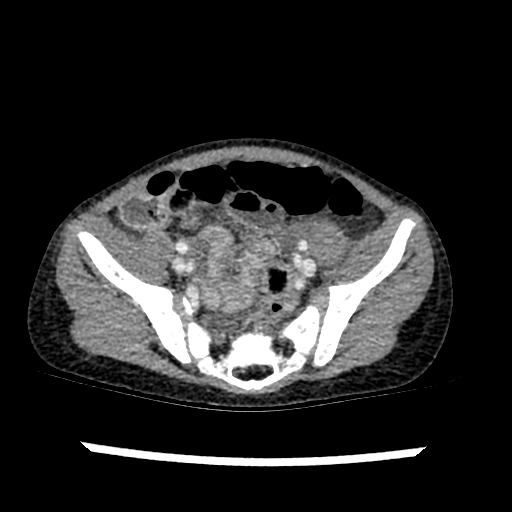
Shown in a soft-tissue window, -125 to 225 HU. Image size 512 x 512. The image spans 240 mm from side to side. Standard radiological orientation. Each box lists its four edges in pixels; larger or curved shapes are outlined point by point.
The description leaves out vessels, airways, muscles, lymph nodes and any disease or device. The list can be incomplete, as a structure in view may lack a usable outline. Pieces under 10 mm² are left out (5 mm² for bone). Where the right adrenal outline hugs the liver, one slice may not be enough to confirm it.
Axial CT image, female, 6 years old, with intravenous contrast.
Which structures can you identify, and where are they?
Small intestine at left=118, top=169, right=176, bottom=230; outline (242, 191) (250, 191) (262, 200) (277, 204) (286, 216) (277, 234) (282, 256) (270, 257) (263, 263) (260, 288) (252, 307) (237, 313) (210, 311) (202, 306) (194, 275) (194, 257) (178, 220) (192, 214) (196, 207) (217, 206) (229, 194). Large intestine: outline (236, 159) (317, 164) (331, 178) (344, 176) (351, 181) (365, 198) (365, 211) (358, 217) (340, 217) (330, 213) (291, 216) (276, 202) (263, 199) (251, 190) (239, 190) (229, 193) (215, 205) (196, 205) (187, 215) (172, 216) (168, 212) (168, 198) (183, 170); left=258, top=258, right=294, bottom=325. The skeleton is at outline (404, 220) (410, 220) (413, 226) (401, 258) (360, 300) (331, 358) (318, 365) (314, 360) (316, 347) (313, 346) (304, 355) (300, 367) (257, 389) (246, 389) (203, 371) (194, 356) (186, 362) (178, 359) (164, 346) (141, 306) (98, 269) (79, 237) (82, 232) (90, 234) (131, 275) (146, 284) (168, 290) (172, 308) (183, 329) (193, 323) (207, 335) (207, 355) (215, 365) (229, 356) (237, 339) (247, 334) (258, 334) (269, 338) (269, 347) (279, 358) (277, 366) (282, 370) (296, 350) (294, 342) (284, 332) (286, 328) (309, 307) (317, 310) (321, 325) (329, 305) (331, 287) (355, 282) (367, 275) (385, 255) with a hole (250, 363) (267, 363) (274, 370) (262, 380) (242, 381) (233, 376) (231, 371) (235, 366). The outer skin contour is at outline (240, 138) (282, 140) (311, 148) (399, 192) (419, 206) (429, 218) (449, 264) (452, 305) (443, 342) (430, 365) (418, 377) (404, 385) (372, 393) (278, 407) (222, 407) (169, 399) (85, 379) (56, 369) (38, 354) (27, 323) (30, 293) (44, 252) (69, 213) (104, 188) (174, 152) (206, 142).